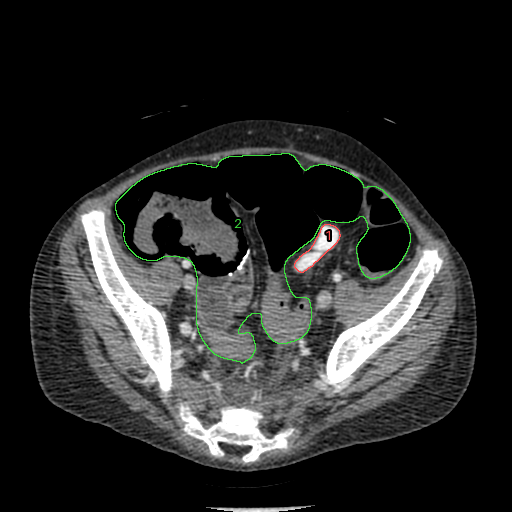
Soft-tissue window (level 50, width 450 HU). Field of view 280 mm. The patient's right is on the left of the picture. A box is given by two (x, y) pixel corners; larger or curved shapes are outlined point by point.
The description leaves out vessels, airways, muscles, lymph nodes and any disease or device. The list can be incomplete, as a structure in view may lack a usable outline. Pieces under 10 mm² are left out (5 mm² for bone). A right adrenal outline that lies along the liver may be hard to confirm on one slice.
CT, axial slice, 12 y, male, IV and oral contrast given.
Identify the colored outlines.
1: small intestine
2: large intestine
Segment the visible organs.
| Structure | Location |
|---|---|
| Large intestine | outline (281, 153) (293, 155) (305, 170) (313, 165) (326, 164) (357, 177) (364, 187) (382, 189) (407, 223) (410, 242) (395, 268) (380, 277) (369, 278) (361, 271) (356, 253) (356, 246) (368, 228) (365, 219) (360, 216) (349, 222) (323, 221) (314, 237) (291, 255) (284, 265) (292, 293) (309, 299) (311, 319) (307, 332) (294, 341) (277, 343) (263, 328) (261, 315) (252, 313) (238, 332) (251, 333) (255, 350) (249, 359) (241, 363) (214, 354) (198, 332) (197, 277) (192, 263) (178, 256) (164, 256) (157, 260) (136, 256) (124, 241) (124, 225) (116, 214) (115, 203) (137, 181) (166, 168) (187, 163) (215, 167) (228, 156) |
| Small intestine | outline (324, 224) (330, 224) (335, 226) (339, 230) (339, 239) (312, 266) (303, 272) (298, 271) (294, 267) (295, 261) (299, 256) (311, 247) (321, 227) |
| Bones | outline (92, 211) (103, 214) (111, 253) (126, 281) (163, 317) (170, 347) (171, 382) (167, 390) (161, 387) (155, 372) (142, 358) (124, 320) (100, 285) (82, 222) (82, 217); outline (183, 407) (204, 429) (208, 429) (218, 423) (222, 419) (222, 413) (225, 410) (245, 409) (256, 412) (259, 415) (257, 421) (259, 432) (266, 439) (271, 440) (278, 434) (288, 431) (289, 434) (285, 439) (286, 445) (265, 450) (254, 460) (245, 461) (244, 457) (252, 449) (249, 444) (219, 441) (217, 445) (221, 454) (216, 455) (211, 452) (202, 439) (186, 431) (186, 423) (181, 416) (181, 408); outline (426, 250) (434, 250) (441, 264) (410, 318) (351, 374) (342, 387) (338, 389) (329, 383) (326, 380) (326, 367) (338, 337) (384, 308) (404, 286) |
| Skin surface | outline (254, 119) (322, 126) (356, 139) (404, 182) (461, 256) (471, 280) (475, 302) (475, 358) (463, 395) (441, 419) (400, 437) (337, 449) (283, 467) (230, 471) (195, 463) (77, 417) (55, 405) (42, 390) (30, 338) (30, 289) (38, 254) (57, 220) (86, 193) (148, 157) (215, 126) |